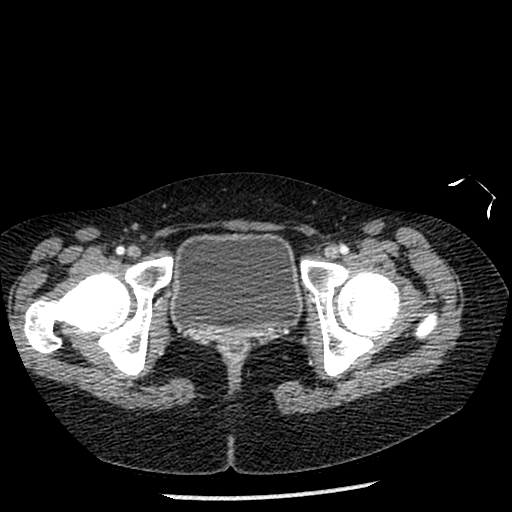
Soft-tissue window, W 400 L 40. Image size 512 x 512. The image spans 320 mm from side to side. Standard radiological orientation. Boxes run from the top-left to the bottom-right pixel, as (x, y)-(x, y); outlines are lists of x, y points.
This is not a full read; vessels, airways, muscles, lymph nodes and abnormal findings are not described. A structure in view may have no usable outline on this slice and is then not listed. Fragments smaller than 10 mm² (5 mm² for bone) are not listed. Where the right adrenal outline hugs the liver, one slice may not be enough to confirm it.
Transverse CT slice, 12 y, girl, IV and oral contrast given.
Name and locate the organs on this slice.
Head of the right femur: outline (100, 272) (117, 278) (128, 292) (129, 308) (123, 322) (110, 329) (93, 332) (55, 318) (52, 330) (61, 340) (60, 347) (51, 353) (35, 349) (28, 341) (24, 328) (29, 306) (39, 299) (59, 298) (89, 276); area 18.6 cm²
Bladder: outline (259, 232) (279, 235) (291, 247) (302, 305) (299, 320) (292, 326) (227, 331) (176, 327) (170, 318) (169, 305) (174, 289) (173, 268) (178, 244) (189, 236) (203, 233); area 45.7 cm²
Uterus with cervix: (212, 330)-(260, 339); area 1.2 cm²
Rectum: (219, 339)-(250, 360); area 2.1 cm²
Head of the left femur: outline (365, 273) (382, 275) (391, 281) (399, 292) (399, 310) (393, 324) (388, 330) (375, 335) (361, 334) (349, 328) (342, 320) (337, 305) (338, 296) (345, 284) (353, 277); (416, 312)-(437, 336); area 13.6 cm²
Remaining bones: outline (167, 256) (172, 259) (171, 277) (164, 286) (153, 293) (151, 298) (152, 316) (144, 366) (135, 375) (128, 375) (118, 369) (98, 341) (111, 329) (121, 327) (135, 315) (137, 299) (133, 288) (125, 280) (126, 271) (141, 262); outline (303, 260) (334, 263) (348, 271) (345, 280) (333, 288) (332, 307) (335, 320) (342, 329) (353, 334) (357, 333) (373, 344) (368, 351) (358, 356) (342, 372) (333, 376) (329, 375) (324, 368) (320, 319) (316, 303) (312, 300) (315, 296) (302, 279) (301, 263)
Body surface (skin): outline (224, 172) (286, 176) (375, 206) (426, 214) (456, 227) (481, 249) (504, 281) (509, 298) (487, 363) (466, 400) (452, 415) (373, 455) (333, 467) (287, 475) (246, 475) (222, 471) (188, 476) (137, 471) (105, 461) (72, 433) (38, 389) (14, 339) (1, 297) (1, 233) (37, 216) (104, 208) (172, 182)